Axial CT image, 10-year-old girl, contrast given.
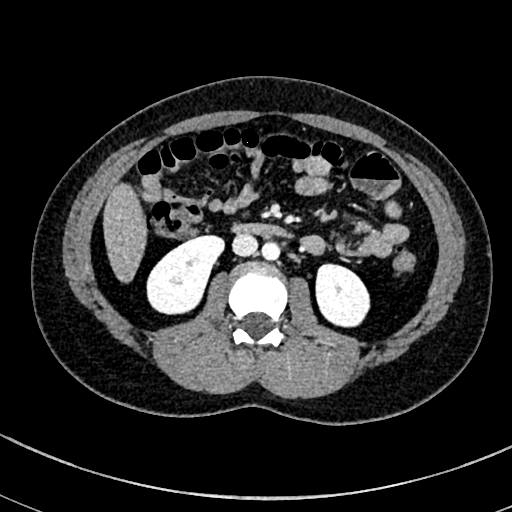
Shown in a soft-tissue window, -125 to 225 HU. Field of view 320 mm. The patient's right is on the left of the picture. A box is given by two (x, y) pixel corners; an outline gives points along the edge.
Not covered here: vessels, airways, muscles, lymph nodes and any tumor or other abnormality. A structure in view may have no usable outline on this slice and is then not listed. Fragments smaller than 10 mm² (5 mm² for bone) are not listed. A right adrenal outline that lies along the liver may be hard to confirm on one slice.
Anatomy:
| Structure | Location |
|---|---|
| Vertebral canal | outline (255, 311) (267, 314) (272, 321) (271, 329) (266, 334) (259, 337) (250, 335) (242, 327) (242, 320) (244, 316) (250, 312) |
| Liver | outline (123, 182) (129, 183) (135, 191) (143, 211) (146, 228) (146, 243) (141, 262) (135, 275) (127, 283) (120, 282) (111, 267) (103, 233) (103, 212) (107, 198) (114, 186) |
| Duodenum | outline (233, 223) (262, 223) (280, 226) (294, 234) (295, 237) (288, 238) (280, 235) (273, 235) (264, 239) (253, 233) (237, 233) (232, 231) (230, 228) (230, 226) |
| Small bowel | outline (274, 131) (308, 139) (310, 156) (320, 158) (329, 166) (332, 187) (316, 195) (296, 193) (293, 189) (296, 179) (309, 174) (304, 170) (295, 173) (288, 158) (266, 157) (253, 181) (261, 197) (232, 213) (209, 211) (192, 200) (175, 204) (165, 198) (146, 201) (138, 193) (140, 176) (135, 169) (138, 158) (173, 138) (189, 135) (196, 158) (174, 175) (164, 173) (161, 185) (191, 199) (199, 198) (209, 187) (213, 190) (209, 200) (219, 198) (224, 202) (229, 196) (240, 192) (248, 177) (252, 158) (244, 152) (258, 149) (262, 137); outline (307, 234) (316, 234) (323, 238) (325, 242) (325, 250) (320, 256) (316, 256) (309, 253) (300, 245) (299, 239); outline (369, 149) (383, 152) (398, 170) (402, 183) (391, 198) (401, 205) (403, 211) (401, 218) (394, 221) (407, 226) (410, 231) (409, 237) (405, 241) (395, 243) (389, 255) (382, 259) (373, 255) (354, 257) (342, 255) (336, 250) (333, 240) (334, 231) (337, 231) (345, 236) (352, 246) (359, 246) (368, 232) (353, 233) (352, 226) (358, 218) (378, 231) (385, 222) (394, 221) (384, 214) (384, 206) (378, 198) (356, 190) (349, 181) (350, 166) (358, 156) |
| Large bowel | outline (157, 200) (167, 201) (174, 209) (186, 202) (196, 203) (203, 213) (203, 221) (198, 233) (183, 241) (164, 236) (149, 235) (147, 233) (145, 211) (151, 203); outline (232, 126) (250, 126) (256, 129) (260, 136) (260, 143) (255, 149) (242, 149) (242, 160) (238, 163) (222, 170) (212, 169) (206, 161) (206, 156) (198, 151) (194, 141) (194, 135) (207, 129); outline (320, 138) (333, 139) (342, 145) (348, 162) (348, 166) (346, 168) (341, 169) (332, 167) (323, 158) (319, 156) (313, 156) (311, 154) (312, 143); outline (397, 244) (405, 245) (407, 249) (417, 257) (417, 262) (413, 274) (408, 279) (405, 280) (396, 278) (391, 271) (394, 256) (394, 247) |
| Right kidney | outline (208, 234) (221, 237) (225, 244) (213, 264) (199, 304) (189, 311) (175, 315) (165, 314) (153, 308) (146, 295) (146, 281) (152, 268) (172, 249) (192, 238) |
| Left kidney | outline (324, 263) (346, 267) (355, 273) (365, 285) (369, 294) (370, 305) (369, 310) (357, 326) (342, 327) (328, 321) (322, 315) (316, 300) (315, 283) (317, 269) |
| Bone | outline (258, 272) (264, 276) (277, 278) (285, 288) (287, 298) (277, 320) (263, 311) (250, 311) (239, 318) (228, 301) (232, 288) (241, 277) (248, 273); (233, 329)-(253, 344); (258, 328)-(282, 346) |
| Body surface (skin) | outline (241, 76) (310, 80) (382, 108) (433, 144) (460, 174) (477, 201) (489, 235) (493, 267) (487, 322) (479, 345) (466, 366) (447, 386) (421, 405) (393, 417) (351, 425) (301, 421) (255, 407) (199, 417) (153, 415) (96, 394) (71, 375) (48, 347) (34, 313) (30, 267) (38, 222) (58, 182) (100, 137) (132, 114) (179, 92) |